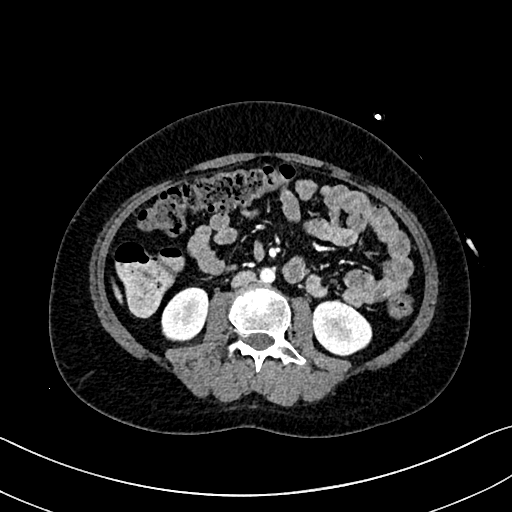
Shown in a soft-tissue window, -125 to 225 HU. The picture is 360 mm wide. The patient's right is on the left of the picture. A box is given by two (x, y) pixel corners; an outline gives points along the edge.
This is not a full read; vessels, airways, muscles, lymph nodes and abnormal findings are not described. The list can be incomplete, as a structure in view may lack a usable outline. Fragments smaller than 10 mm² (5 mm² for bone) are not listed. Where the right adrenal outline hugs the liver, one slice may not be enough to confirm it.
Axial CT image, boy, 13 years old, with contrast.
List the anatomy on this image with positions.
| Label | Position |
|---|---|
| Liver | (112, 281)-(122, 301) |
| Large intestine | outline (131, 239) (137, 241) (149, 254) (165, 246) (177, 246) (184, 259) (184, 265) (177, 273) (174, 283) (163, 293) (156, 310) (146, 318) (136, 317) (131, 312) (123, 285) (114, 269) (116, 246); outline (283, 163) (294, 166) (295, 177) (255, 198) (247, 207) (237, 207) (224, 214) (189, 211) (185, 214) (185, 228) (175, 237) (169, 237) (160, 229) (142, 230) (136, 227) (137, 210) (151, 206) (165, 188) (195, 177) (210, 177) (220, 172); (386, 293)-(413, 319) |
| Right kidney | (161, 287)-(208, 340) |
| Small intestine | outline (214, 214) (228, 216) (230, 228) (237, 233) (235, 239) (228, 244) (219, 245) (211, 238) (209, 239) (209, 247) (221, 261) (223, 260) (225, 264) (219, 275) (212, 275) (202, 270) (198, 265) (198, 261) (187, 250) (189, 238) (195, 233) (199, 226) (208, 224); (254, 240)-(264, 260); outline (298, 179) (314, 182) (320, 188) (345, 185) (351, 191) (367, 195) (374, 205) (388, 208) (410, 241) (408, 258) (414, 269) (404, 291) (394, 292) (383, 301) (363, 303) (358, 307) (343, 299) (347, 288) (344, 276) (350, 269) (360, 268) (376, 280) (382, 278) (383, 263) (391, 258) (388, 246) (378, 240) (368, 223) (350, 246) (337, 246) (305, 233) (302, 229) (304, 221) (314, 217) (330, 219) (323, 197) (317, 192) (305, 201) (298, 201) (300, 220) (288, 221) (282, 208) (280, 189) (289, 184) (297, 196); outline (295, 255) (301, 256) (305, 260) (309, 272) (320, 278) (321, 284) (327, 292) (324, 296) (317, 298) (310, 295) (306, 291) (306, 279) (304, 277) (291, 283) (287, 282) (283, 278) (281, 273) (281, 268) (283, 264) |
| Left kidney | (312, 301)-(371, 355) |
| Bones | outline (257, 288) (266, 288) (285, 300) (289, 308) (289, 324) (283, 333) (283, 338) (305, 360) (303, 363) (299, 364) (293, 361) (284, 363) (280, 357) (267, 355) (259, 370) (256, 371) (255, 361) (251, 355) (243, 355) (237, 347) (230, 350) (230, 346) (238, 341) (255, 350) (264, 350) (275, 341) (272, 336) (261, 331) (248, 334) (240, 333) (230, 320) (230, 311) (236, 298) |
| Skin surface | outline (252, 100) (315, 108) (375, 135) (421, 177) (464, 242) (471, 309) (463, 355) (445, 388) (430, 403) (404, 419) (335, 437) (294, 437) (255, 427) (190, 435) (161, 433) (128, 425) (92, 408) (72, 391) (58, 370) (48, 327) (52, 276) (66, 229) (84, 199) (127, 152) (168, 124) (216, 106) |